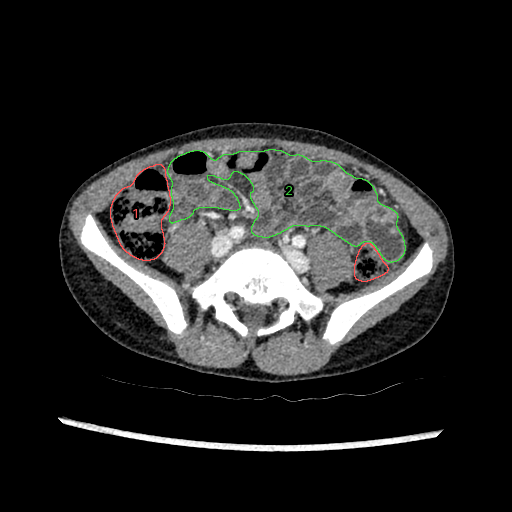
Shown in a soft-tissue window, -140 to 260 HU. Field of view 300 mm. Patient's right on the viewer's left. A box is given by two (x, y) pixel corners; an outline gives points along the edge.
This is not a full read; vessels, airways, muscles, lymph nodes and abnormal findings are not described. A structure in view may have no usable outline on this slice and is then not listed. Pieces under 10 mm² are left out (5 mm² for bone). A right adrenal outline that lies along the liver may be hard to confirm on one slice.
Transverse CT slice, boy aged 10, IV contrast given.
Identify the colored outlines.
1: large intestine
2: small intestine
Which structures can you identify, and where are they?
- Small intestine: outline (268, 149) (299, 154) (312, 161) (331, 161) (354, 177) (367, 180) (373, 186) (377, 200) (397, 213) (396, 225) (405, 245) (403, 255) (396, 261) (387, 261) (371, 242) (364, 241) (354, 246) (319, 225) (293, 225) (269, 237) (254, 235) (251, 226) (258, 211) (250, 198) (253, 186) (237, 171) (228, 179) (213, 175) (207, 178) (231, 190) (237, 197) (239, 209) (199, 207) (185, 219) (169, 221) (173, 201) (172, 182) (167, 169) (174, 158) (193, 150) (203, 151) (215, 160) (223, 154); about 49.5 cm² on this slice
- Large intestine: outline (155, 164) (161, 164) (165, 169) (170, 196) (169, 209) (161, 220) (165, 243) (162, 252) (156, 258) (142, 260) (130, 255) (120, 245) (112, 226) (110, 207) (115, 195) (122, 188) (129, 186) (140, 171); (354, 243)-(388, 281); about 17.7 cm² on this slice
- Skeleton: outline (88, 215) (92, 217) (104, 239) (118, 257) (144, 275) (166, 284) (176, 293) (186, 323) (180, 333) (173, 332) (167, 326) (153, 300) (137, 283) (106, 259) (88, 249) (81, 242) (82, 228); outline (252, 248) (269, 250) (287, 262) (301, 284) (321, 300) (321, 309) (308, 319) (295, 311) (289, 325) (261, 335) (258, 335) (258, 330) (275, 325) (282, 312) (289, 308) (290, 304) (285, 298) (275, 297) (266, 303) (252, 303) (234, 291) (227, 291) (223, 300) (237, 320) (247, 328) (245, 335) (219, 320) (212, 304) (204, 309) (193, 296) (194, 289) (211, 277) (233, 254); outline (426, 243) (432, 251) (432, 266) (426, 274) (372, 306) (360, 316) (339, 341) (332, 344) (324, 338) (323, 335) (331, 315) (339, 305) (381, 289) (392, 282) (414, 260)
- Outer skin contour: outline (237, 122) (295, 125) (336, 136) (397, 170) (437, 205) (451, 232) (453, 277) (440, 316) (421, 339) (392, 357) (354, 372) (270, 383) (203, 373) (136, 353) (111, 339) (87, 316) (68, 288) (59, 252) (62, 217) (75, 191) (101, 169) (137, 150) (193, 130)